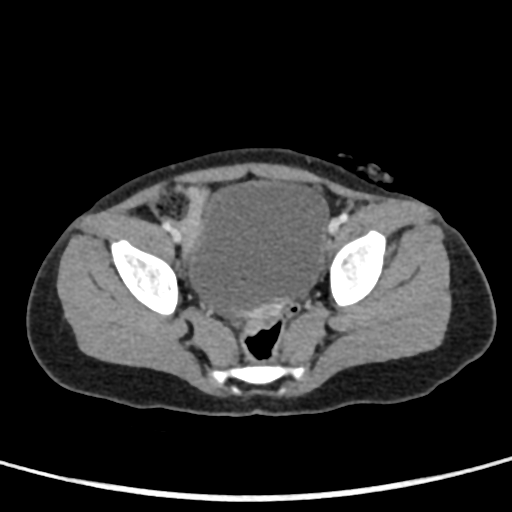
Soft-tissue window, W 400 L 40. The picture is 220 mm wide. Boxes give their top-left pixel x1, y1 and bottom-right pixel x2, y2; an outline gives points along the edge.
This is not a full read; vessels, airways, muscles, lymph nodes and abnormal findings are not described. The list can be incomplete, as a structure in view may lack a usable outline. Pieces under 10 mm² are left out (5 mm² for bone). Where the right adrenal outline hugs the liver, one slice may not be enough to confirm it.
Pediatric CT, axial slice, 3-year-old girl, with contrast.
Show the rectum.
At x1=241 y1=316 x2=284 y2=363; 2.9 cm².
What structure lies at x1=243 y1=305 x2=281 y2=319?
Uterus and cervix.
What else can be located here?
Large intestine: x1=149 y1=186 x2=193 y2=224; x1=282 y1=302 x2=300 y2=317; 3.0 cm²
Small intestine: outline [189, 186, 207, 187, 210, 189, 210, 192, 185, 268, 182, 258, 182, 237, 178, 227, 183, 226, 189, 221, 194, 210, 195, 197, 194, 194, 188, 188]; 1.9 cm²
Urinary bladder: outline [256, 181, 304, 186, 325, 200, 328, 219, 320, 267, 314, 282, 290, 300, 244, 311, 229, 311, 208, 303, 197, 293, 190, 277, 190, 262, 213, 196, 228, 186]; 27.0 cm²
Bones: outline [121, 240, 125, 240, 140, 251, 160, 259, 172, 270, 176, 278, 177, 301, 171, 313, 162, 314, 148, 307, 126, 285, 118, 271, 112, 253, 112, 245]; x1=214 y1=366 x2=303 y2=382; outline [373, 230, 381, 234, 385, 240, 382, 266, 377, 281, 361, 299, 352, 304, 340, 305, 336, 301, 331, 288, 331, 267, 334, 259, 347, 244]
Skin surface: outline [258, 146, 287, 148, 328, 158, 381, 186, 397, 188, 442, 215, 461, 234, 475, 255, 493, 297, 495, 330, 484, 352, 453, 377, 415, 399, 385, 405, 353, 405, 323, 413, 287, 417, 208, 417, 156, 408, 140, 409, 77, 393, 57, 383, 33, 353, 27, 331, 27, 308, 36, 275, 61, 234, 95, 202, 137, 176, 209, 152]